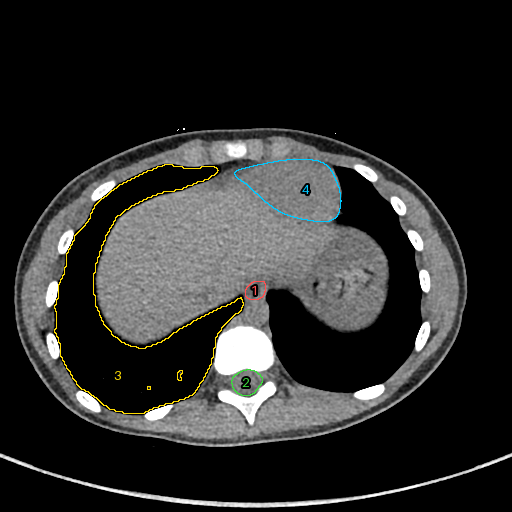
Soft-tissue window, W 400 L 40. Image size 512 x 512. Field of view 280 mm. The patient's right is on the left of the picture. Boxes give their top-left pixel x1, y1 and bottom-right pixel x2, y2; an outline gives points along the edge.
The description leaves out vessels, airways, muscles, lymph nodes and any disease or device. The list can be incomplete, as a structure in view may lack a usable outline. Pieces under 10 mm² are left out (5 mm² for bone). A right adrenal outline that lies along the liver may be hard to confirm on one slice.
CT, axial slice, female, 13 years old.
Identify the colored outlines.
1: esophagus
2: vertebral canal
3: right lung
4: heart
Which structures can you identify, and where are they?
Right lung: outline [164, 164, 184, 168, 214, 166, 218, 170, 203, 181, 148, 197, 115, 218, 101, 246, 93, 274, 95, 305, 103, 323, 122, 342, 144, 348, 237, 298, 241, 297, 243, 305, 217, 334, 211, 364, 192, 395, 144, 413, 123, 413, 103, 405, 72, 378, 60, 356, 60, 344, 54, 332, 54, 305, 66, 265, 66, 253, 74, 235, 90, 217, 94, 205, 119, 184]
Liver: outline [221, 179, 240, 183, 282, 216, 335, 228, 311, 259, 291, 277, 253, 279, 237, 295, 194, 315, 148, 343, 119, 336, 102, 311, 96, 279, 100, 254, 112, 226, 123, 213, 151, 198]
Vertebral canal: x1=231 y1=369 x2=262 y2=395
Heart: outline [286, 159, 318, 160, 330, 168, 339, 187, 341, 200, 335, 218, 329, 221, 313, 221, 284, 214, 265, 202, 234, 174, 241, 168]
Esophagus: x1=245 y1=281 x2=265 y2=299
Left lung: outline [338, 168, 354, 170, 389, 203, 413, 247, 413, 261, 421, 289, 421, 324, 409, 354, 385, 380, 354, 391, 331, 391, 306, 385, 288, 372, 274, 347, 270, 304, 266, 298, 272, 290, 283, 290, 317, 322, 333, 332, 346, 335, 367, 330, 382, 315, 390, 291, 390, 261, 372, 235, 356, 225, 340, 221, 344, 212]
Stomach: outline [341, 227, 356, 230, 379, 246, 387, 266, 385, 278, 374, 288, 344, 303, 310, 307, 300, 295, 295, 278]
Spleen: outline [383, 284, 385, 284, 387, 288, 380, 310, 369, 322, 361, 327, 351, 329, 337, 327, 327, 323, 316, 314, 316, 311, 319, 308, 348, 304, 371, 293]
Bone: x1=46 y1=281 x2=57 y2=306; x1=46 y1=334 x2=59 y2=358; x1=58 y1=230 x2=73 y2=253; x1=76 y1=391 x2=99 y2=411; x1=91 y1=181 x2=114 y2=200; x1=145 y1=405 x2=171 y2=420; x1=214 y1=326 x2=273 y2=374; outline [267, 382, 271, 382, 274, 385, 275, 391, 259, 405, 255, 411, 254, 420, 252, 423, 250, 423, 247, 420, 245, 415, 237, 407, 230, 403, 222, 401, 218, 396, 219, 392, 227, 390, 239, 396, 249, 398, 255, 395, 259, 391, 259, 389]; x1=227 y1=144 x2=245 y2=156; x1=354 y1=385 x2=384 y2=399; x1=355 y1=165 x2=377 y2=181; x1=391 y1=197 x2=406 y2=214; x1=408 y1=230 x2=423 y2=250; x1=416 y1=322 x2=429 y2=350; x1=420 y1=270 x2=430 y2=291
Body surface (skin): outline [238, 128, 286, 128, 333, 138, 391, 164, 419, 186, 449, 224, 463, 257, 466, 299, 455, 340, 427, 379, 399, 402, 364, 421, 314, 437, 233, 447, 199, 447, 120, 433, 87, 421, 62, 404, 43, 383, 18, 334, 14, 283, 18, 260, 28, 235, 51, 200, 72, 179, 95, 164, 165, 136]